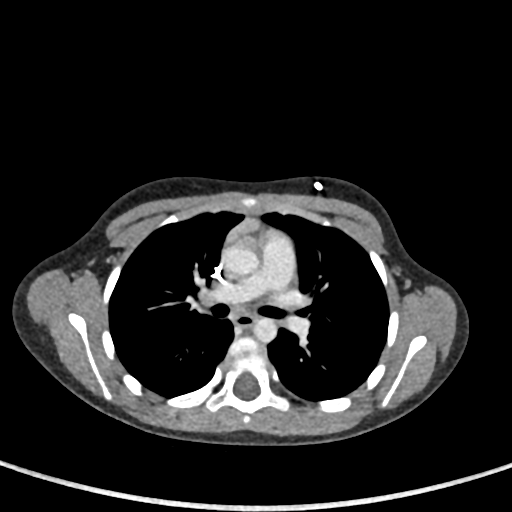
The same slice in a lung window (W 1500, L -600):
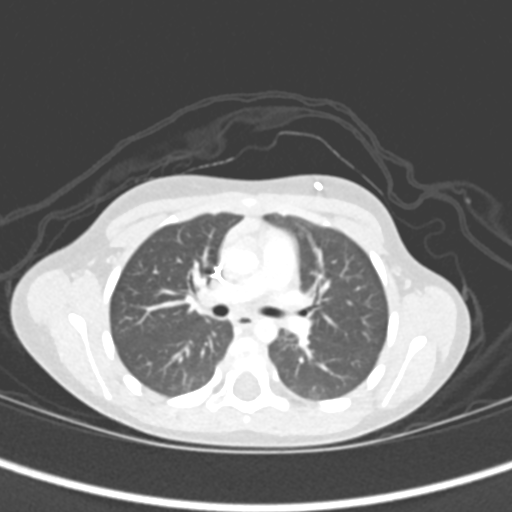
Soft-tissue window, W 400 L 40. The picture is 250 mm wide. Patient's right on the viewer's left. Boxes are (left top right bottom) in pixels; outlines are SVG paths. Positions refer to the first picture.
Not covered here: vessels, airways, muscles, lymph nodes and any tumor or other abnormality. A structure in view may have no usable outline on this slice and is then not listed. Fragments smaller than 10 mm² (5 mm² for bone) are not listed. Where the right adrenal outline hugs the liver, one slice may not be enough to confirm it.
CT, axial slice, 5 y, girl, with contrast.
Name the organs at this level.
Spinal canal, right lung, left lung, thymus and esophagus.
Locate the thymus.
Outline M248 218H255L259 220L260 224L254 230L243 233L227 244L226 239L231 229Z.
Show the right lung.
Outline M221 212L237 214L240 219L223 237L213 271L208 277L202 275L200 265L194 261L191 269L193 290L189 289L182 299L146 308L149 312L187 304L189 312L227 320L233 331L209 380L196 389L169 397L147 387L120 359L110 331V299L126 263L151 234L169 224L185 222L201 214Z.
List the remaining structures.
- Spinal canal: outline M242 373L252 374L259 385V394L251 399H243L234 394V385L236 379Z
- Left lung: outline M268 214L296 216L342 232L366 253L383 286L387 300V333L377 361L363 381L338 397L309 399L295 393L282 382L268 355V346L281 329L293 334L297 345L309 357L311 355L308 335L312 325L311 309L316 300L312 290L304 292L300 287L296 240L284 229L266 221L264 218Z
- Esophagus: (233 314 255 328)
- Skeleton: outline M71 314H76L80 316L85 323L86 340L89 344L91 357L95 362L94 365L104 383L109 397L105 394L98 381L96 373L92 367L90 358L86 353V347L82 336L69 320Z; (102 333 113 357); (104 269 119 299); (124 376 140 394); outline M252 354H255L262 360L267 373L269 389L275 396L286 402L287 406L284 409L268 405L252 412H245L231 405H223L215 410H211L204 401L190 407H176L170 404L173 398L194 392L205 386L217 371L220 372L221 377L211 388L210 392L213 395L218 393L225 383L226 375L236 368L237 362Z with a hole M244 369L249 370L257 378L261 389L260 394L251 401H243L232 392L235 378Z; (232 340 255 352); (321 398 349 411); (368 366 383 387); (371 253 385 280); outline M419 336H422L425 339V343L409 359L405 365V368L399 381L393 389L388 400L384 402L385 398L392 389L407 358L410 343Z; (388 314 397 343)
- Outer skin contour: outline M181 176L239 181L322 176L344 180L368 192L384 208L410 255L449 284L463 303L468 320L467 340L452 371L428 398L394 421L349 439L303 446H230L169 439L123 423L76 396L38 362L21 340L12 312L16 290L34 266L72 243L124 194L148 182Z